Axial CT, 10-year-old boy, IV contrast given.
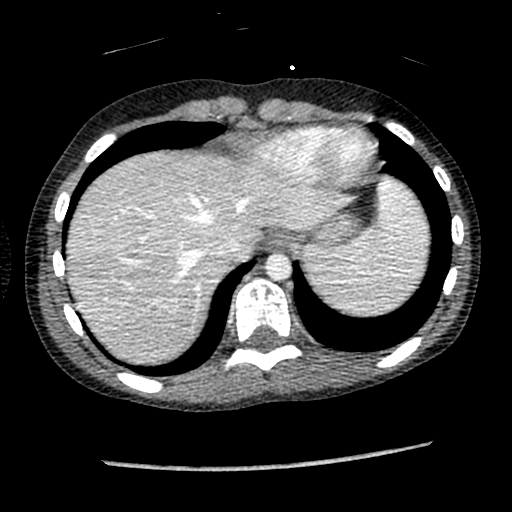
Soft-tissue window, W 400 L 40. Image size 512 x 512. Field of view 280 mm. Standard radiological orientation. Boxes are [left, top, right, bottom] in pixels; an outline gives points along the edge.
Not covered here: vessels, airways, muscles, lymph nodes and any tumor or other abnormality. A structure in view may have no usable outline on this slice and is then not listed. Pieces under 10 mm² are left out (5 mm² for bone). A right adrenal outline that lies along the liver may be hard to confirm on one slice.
Outlined structures:
[{"structure": "liver", "location": ["outline 162,150 199,151 224,156 291,186 328,190 353,196 354,199 299,233 276,226 267,227 257,251 234,267 214,288 203,327 190,347 170,361 136,365 109,351 80,315 68,282 66,240 76,205 99,175 126,158"]},
{"structure": "right lung", "location": ["outline 162,122 213,122 221,125 223,130 209,139 186,147 150,149 120,159 95,176 85,186 72,206 73,197 84,173 101,154 130,132", "outline 245,264 248,264 249,268 241,276 231,293 229,307 219,341 204,361 191,369 165,375 150,375 136,368 164,366 183,356 199,339 209,323 214,309 215,294 218,287 227,276"]},
{"structure": "heart", "location": ["outline 326,122 359,124 377,140 379,147 372,168 354,187 332,188 289,181 259,169 243,156 246,149 263,136 295,126"]},
{"structure": "spinal canal", "location": ["[251, 328, 280, 353]"]},
{"structure": "esophagus", "location": ["[268, 231, 288, 250]"]},
{"structure": "left lung", "location": ["outline 377,125 396,136 420,157 443,192 449,210 449,267 435,306 409,336 381,349 338,349 319,341 304,324 294,297 296,267 310,290 328,308 344,317 368,320 389,315 406,304 421,287 431,265 434,243 428,214 416,192 386,170 387,162 375,129"]},
{"structure": "spleen", "location": ["outline 384,176 395,178 409,187 424,209 430,232 427,265 417,287 396,308 377,316 351,316 337,310 312,290 300,263 300,253 306,242 337,246 359,234 373,217 376,186"]},
{"structure": "stomach", "location": ["[307, 211, 360, 243]"]},
{"structure": "bones", "location": ["[53, 251, 64, 276]", "[54, 193, 69, 221]", "[64, 305, 82, 335]", "outline 108,134 112,135 114,138 111,143 92,160 87,161 86,154 90,148 99,139", "[118, 373, 161, 392]", "outline 288,345 292,345 297,348 300,351 300,354 293,358 281,359 268,369 262,369 255,364 249,362 236,363 227,366 228,360 238,349 248,349 263,354 267,354 273,350", "[235, 279, 290, 340]", "outline 414,338 419,338 420,342 409,355 391,366 381,367 378,365 384,358 389,356 401,345", "[387, 123, 413, 144]", "[434, 166, 449, 190]", "[443, 268, 457, 294]", "[452, 216, 463, 243]"]},
{"structure": "skin surface", "location": ["outline 277,78 330,78 377,90 411,111 452,156 471,193 480,234 477,286 459,335 441,353 397,377 360,391 317,401 281,401 225,411 174,411 115,399 81,385 54,362 42,344 28,311 19,271 16,269 1,280 15,261 1,237 16,251 20,248 36,198 48,174 78,130 105,106 139,90 179,80 213,79 251,84"]}]